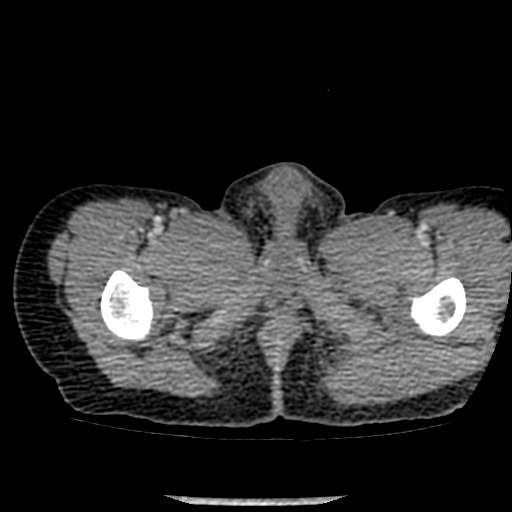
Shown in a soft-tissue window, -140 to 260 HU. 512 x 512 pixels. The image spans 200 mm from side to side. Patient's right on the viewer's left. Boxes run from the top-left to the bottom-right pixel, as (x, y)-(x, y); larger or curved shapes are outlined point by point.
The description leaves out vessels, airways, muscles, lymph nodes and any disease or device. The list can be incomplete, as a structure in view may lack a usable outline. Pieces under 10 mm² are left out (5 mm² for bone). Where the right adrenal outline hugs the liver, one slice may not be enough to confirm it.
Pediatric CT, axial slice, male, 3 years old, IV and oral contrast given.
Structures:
Upper right femur: outline (118, 269) (125, 272) (137, 285) (147, 288) (147, 297) (151, 305) (152, 315) (149, 331) (141, 338) (132, 339) (117, 335) (109, 329) (103, 319) (100, 310) (102, 293) (111, 275); area 4.2 cm². The upper left femur is at (410, 277)-(466, 336); area 3.6 cm². Body surface (skin) at outline (276, 163) (293, 163) (307, 168) (329, 183) (350, 204) (361, 208) (406, 193) (463, 186) (490, 188) (508, 203) (511, 282) (506, 304) (510, 308) (485, 368) (467, 398) (450, 413) (434, 419) (354, 428) (291, 422) (239, 430) (173, 427) (130, 418) (91, 415) (72, 407) (28, 350) (13, 304) (16, 258) (26, 230) (40, 209) (62, 192) (89, 184) (157, 188) (210, 202) (242, 176).